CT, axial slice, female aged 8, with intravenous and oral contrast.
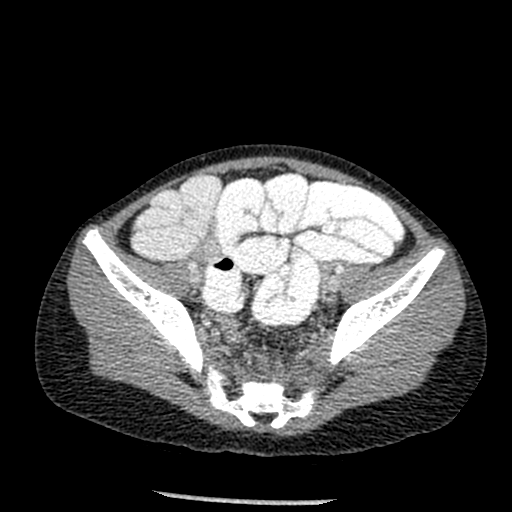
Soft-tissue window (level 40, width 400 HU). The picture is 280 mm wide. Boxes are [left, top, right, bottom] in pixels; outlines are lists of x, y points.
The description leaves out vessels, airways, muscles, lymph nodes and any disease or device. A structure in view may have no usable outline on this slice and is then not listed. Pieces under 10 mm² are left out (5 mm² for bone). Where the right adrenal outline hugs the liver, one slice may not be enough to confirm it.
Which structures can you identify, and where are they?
Small intestine: outline 288,172 295,172 310,183 343,183 373,192 394,211 404,232 402,243 385,260 321,263 315,302 310,313 297,323 271,325 259,321 250,308 227,312 205,305 201,254 196,253 181,261 155,261 138,255 131,247 132,233 139,216 155,197 179,182 201,176 217,176 224,182 248,177 267,179
Large intestine: outline 325,266 334,266 337,270 338,275 337,299 331,303 326,303 321,298 323,268
Skeleton: outline 95,229 129,270 149,286 175,298 185,308 201,350 202,365 199,371 192,367 171,341 110,282 83,242 87,233; outline 210,368 220,376 219,386 228,402 236,401 244,395 242,386 246,383 277,384 283,388 281,395 285,398 284,401 286,403 289,401 298,402 303,398 304,394 311,392 310,397 313,403 310,405 310,413 303,417 298,415 290,417 282,426 276,428 271,423 278,416 277,411 249,410 248,415 254,424 252,426 245,425 234,414 217,408 212,404 210,400 212,394 207,382; outline 436,248 444,253 415,297 361,345 337,362 332,362 333,339 346,311 354,304 387,289
Outer skin contour: outline 252,143 303,146 345,158 397,189 453,243 481,303 487,351 477,383 460,409 443,426 397,443 344,455 259,457 205,453 118,433 63,410 47,396 35,365 36,321 50,275 76,230 100,210 182,160 217,148